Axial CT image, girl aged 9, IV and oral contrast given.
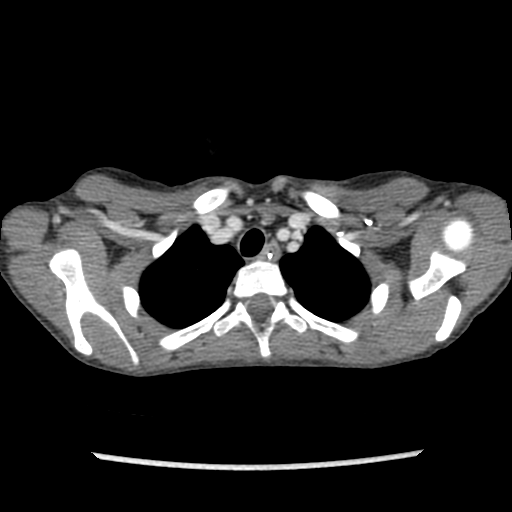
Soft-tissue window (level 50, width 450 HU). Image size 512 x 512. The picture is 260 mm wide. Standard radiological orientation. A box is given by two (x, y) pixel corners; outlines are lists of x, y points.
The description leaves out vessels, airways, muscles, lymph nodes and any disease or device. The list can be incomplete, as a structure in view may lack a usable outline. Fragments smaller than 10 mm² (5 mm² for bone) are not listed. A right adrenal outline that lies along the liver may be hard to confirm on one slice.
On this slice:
- Right lung: outline (193, 225) (198, 226) (212, 244) (227, 244) (238, 252) (245, 234) (256, 229) (261, 233) (261, 248) (254, 255) (242, 257) (243, 264) (235, 272) (223, 301) (215, 310) (184, 327) (171, 327) (156, 319) (143, 306) (140, 279) (144, 271)
- Spinal canal: outline (257, 292) (263, 292) (267, 294) (270, 296) (273, 302) (273, 309) (271, 313) (265, 318) (254, 317) (248, 312) (247, 309) (247, 303) (249, 298)
- Esophagus: (259, 240)-(279, 261)
- Left lung: outline (314, 225) (326, 230) (342, 248) (360, 261) (371, 283) (367, 303) (344, 321) (330, 321) (304, 307) (280, 270) (280, 259) (285, 254) (295, 252) (308, 229)
- Bones: outline (68, 249) (75, 250) (79, 255) (82, 272) (89, 291) (95, 301) (116, 321) (123, 336) (134, 351) (137, 362) (132, 359) (128, 347) (118, 333) (97, 314) (89, 311) (82, 314) (79, 322) (82, 335) (92, 350) (89, 354) (86, 354) (76, 348) (74, 334) (66, 313) (65, 284) (50, 267) (50, 261) (54, 255); (123, 286)-(138, 316); (152, 231)-(176, 257); outline (227, 301) (229, 303) (227, 309) (216, 320) (219, 322) (227, 317) (235, 310) (237, 304) (240, 302) (250, 317) (251, 326) (253, 329) (244, 321) (240, 320) (237, 324) (220, 335) (216, 334) (214, 327) (212, 326) (207, 331) (200, 333) (174, 349) (167, 349) (160, 343) (160, 341) (166, 336) (187, 328) (206, 318); outline (214, 189) (226, 190) (224, 200) (211, 211) (202, 214) (199, 213) (194, 207) (194, 202) (202, 194); outline (257, 261) (268, 262) (277, 267) (286, 290) (283, 294) (269, 294) (264, 291) (258, 291) (248, 296) (238, 296) (234, 293) (240, 270); outline (291, 299) (313, 315) (355, 332) (357, 334) (356, 337) (349, 342) (345, 342) (318, 329) (312, 328) (307, 322) (305, 323) (305, 329) (300, 332) (282, 318) (273, 323) (273, 327) (267, 336) (269, 354) (266, 356) (262, 355) (258, 338) (263, 336) (268, 331) (268, 328) (272, 325) (271, 316) (276, 305) (279, 302) (282, 302) (290, 315) (298, 317) (301, 316) (291, 306); outline (307, 192) (316, 193) (329, 200) (336, 207) (338, 215) (336, 217) (324, 217) (315, 212) (310, 207) (304, 196); (337, 232)-(359, 255); (372, 283)-(388, 313); outline (435, 251) (462, 262) (465, 268) (463, 271) (446, 280) (435, 291) (419, 299) (416, 299) (412, 294) (410, 282) (422, 276) (428, 270) (430, 266) (430, 257); outline (451, 296) (454, 296) (458, 299) (461, 305) (460, 312) (448, 336) (442, 340) (437, 340) (435, 338) (435, 334) (442, 324) (448, 300); outline (457, 220) (463, 221) (468, 224) (471, 229) (471, 236) (469, 243) (465, 247) (462, 249) (454, 250) (451, 249) (444, 240) (444, 231) (447, 226)
- Skin surface: outline (97, 168) (118, 168) (166, 183) (186, 182) (211, 173) (261, 181) (278, 176) (338, 179) (378, 171) (404, 171) (437, 180) (473, 184) (496, 194) (510, 211) (510, 285) (449, 345) (426, 357) (395, 365) (375, 368) (249, 366) (149, 376) (99, 369) (69, 353) (1, 281) (0, 272) (1, 218) (21, 204) (61, 192)